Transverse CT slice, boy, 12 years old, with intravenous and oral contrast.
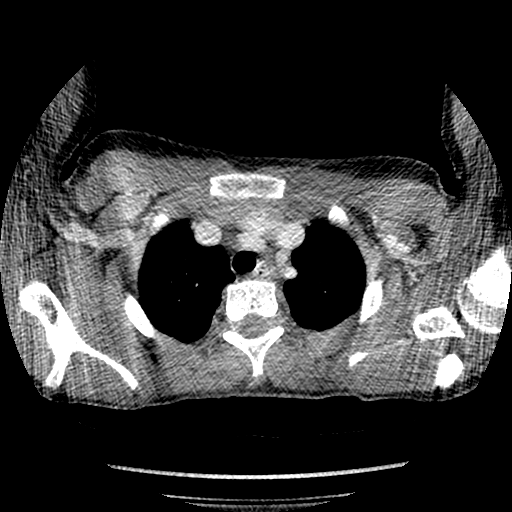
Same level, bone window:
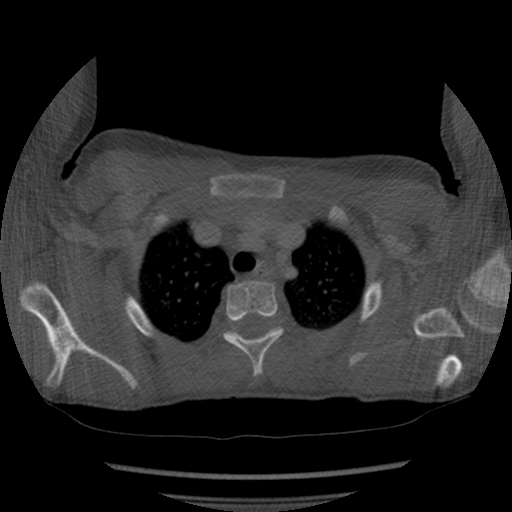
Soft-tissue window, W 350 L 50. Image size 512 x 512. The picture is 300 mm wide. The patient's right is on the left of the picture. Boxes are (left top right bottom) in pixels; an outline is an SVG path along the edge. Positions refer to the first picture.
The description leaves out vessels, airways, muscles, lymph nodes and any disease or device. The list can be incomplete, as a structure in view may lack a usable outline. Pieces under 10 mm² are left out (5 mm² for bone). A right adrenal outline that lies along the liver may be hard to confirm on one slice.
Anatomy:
Right lung: outline M182 222L187 225V231L197 245L202 248L216 246L225 253L233 276L219 292V302L209 326L202 335L190 341H183L159 329L148 316L140 291V271L148 245L155 236Z. Spinal canal at (241 312 267 338). Esophagus at (254 260 271 278). Left lung at outline M316 222H323L347 236L359 253L365 275L357 306L338 322L323 328L300 324L292 314L284 291L285 284L298 275V269L292 262V253L303 244L307 230Z. The skeleton is at outline M34 282L44 284L55 296L71 320L76 332L86 344L123 366L133 376L137 382L134 388L105 361L79 350L73 351L69 355L60 382L58 384L53 381L52 384L46 383L55 362L54 353L48 346L45 328L35 315L20 305L19 299L21 290Z; outline M129 296H131L141 308L153 330V335L147 336L143 334L130 321L124 308L126 299Z; (153 214 167 226); (210 172 284 199); outline M278 326L283 329V332L265 352L262 361V372L255 376L253 375L252 362L248 355L233 344L228 342L223 337L224 332L234 331L245 339H254L263 336L272 328Z; (226 280 277 321); (328 206 348 227); (349 352 366 365); (360 281 382 321); (413 307 464 339); (435 354 463 386); outline M499 249L502 250L510 271L508 273V291L501 325L498 331L493 333L480 331L466 320L460 310V294L467 286L464 281L468 280Z. Outer skin contour: outline M84 69L91 70L95 77V125L101 130H140L252 156H404L427 164L448 184L454 178L442 140V109L448 98L459 102L491 156L510 214V301L491 355L475 385L461 397L447 401L227 397L194 399L141 409H111L60 403L45 397L24 364L1 299V212L22 152L36 125L67 83Z.